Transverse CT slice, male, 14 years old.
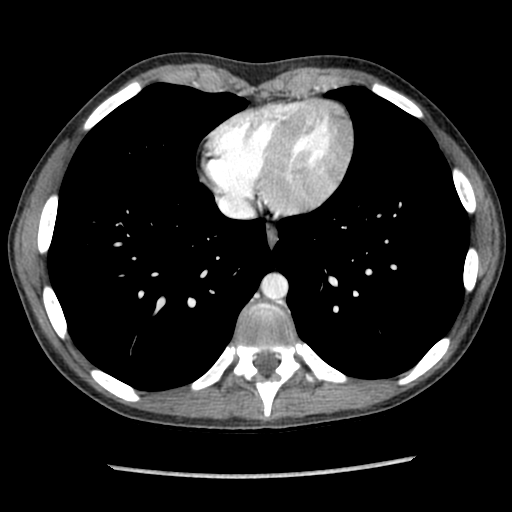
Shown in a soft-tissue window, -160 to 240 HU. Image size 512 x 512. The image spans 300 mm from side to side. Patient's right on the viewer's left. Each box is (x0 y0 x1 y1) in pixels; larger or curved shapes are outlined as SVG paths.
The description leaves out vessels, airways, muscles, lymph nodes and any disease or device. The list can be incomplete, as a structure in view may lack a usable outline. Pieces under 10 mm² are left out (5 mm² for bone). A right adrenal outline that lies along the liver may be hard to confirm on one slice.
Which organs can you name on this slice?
Right lung, heart, spinal canal, esophagus and left lung.
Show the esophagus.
At (265 222 275 235).
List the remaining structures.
- Right lung: outline M158 83L187 86L208 94L227 92L246 101L242 109L201 138L195 149L193 165L197 180L211 194L217 209L225 217L263 222L270 252L266 259L268 271L239 310L231 337L210 367L196 379L182 385L166 389H139L95 365L74 342L50 280L48 251L58 215L60 188L79 145L111 112L146 87Z with a hole M162 294L166 297V304L151 319L149 316L155 300Z with a hole M189 295L196 299L194 308L185 303Z
- Heart: outline M308 97L338 103L349 118L352 151L338 185L319 205L299 214L275 216L264 212L244 219L223 213L214 193L198 174L197 156L203 139L217 126L247 108Z
- Spinal canal: outline M261 352H271L277 355L279 358V365L273 371L267 374L260 372L254 366V358Z
- Left lung: outline M349 86L364 88L386 100L417 119L429 131L447 163L455 193L467 218V250L461 271L463 296L455 318L415 363L388 377L348 375L325 361L299 335L288 304L290 283L272 263V251L280 239L278 223L316 210L339 188L348 171L356 140L354 123L346 104L330 93Z with a hole M324 268L338 279L336 288L326 282Z
- Skeleton: outline M53 197H55L57 201L53 230L49 245L45 250L41 251L38 248L37 241L39 222L44 206L47 201Z; outline M46 288H49L55 295L65 320V331L62 337L54 329L45 308L43 294Z; outline M135 82L139 85L140 88L135 94L117 105L94 124L89 127H86L85 123L89 117L102 103Z; outline M94 371H100L129 386L138 398L135 401H129L112 393L94 379L92 375Z; outline M239 346H243L246 348L252 347L257 349L252 354V364L256 369V372L253 375L247 378L243 373L237 374L234 371L235 367L239 362V356L235 353L233 355V358L223 370L217 380L199 389H195L193 387L194 382L202 377L217 362L227 348L233 347L236 349Z; outline M297 343L308 346L328 366L341 373L344 379L336 382L318 378L303 357L295 351L293 353V358L299 366L279 386L273 397L269 414L265 415L264 403L256 385L258 382L262 384L268 381L278 382L281 379V376L276 372V369L281 363V353L276 351L274 348H294Z; outline M375 84L383 86L403 96L414 104L419 109L421 114L419 116L414 115L380 94H378L373 90Z; outline M443 339H446L448 341V346L444 354L422 374L406 383H400L402 379L410 374L429 350L435 344Z; outline M455 170L460 172L467 179L471 186L475 199V207L472 211L466 209L460 199L454 182Z; outline M471 249L477 255L478 269L475 282L472 288L468 289L464 284V265L466 261V256Z
- Outer skin contour: outline M174 52L214 54L246 62L314 55L361 58L406 80L460 132L495 188L505 225L506 251L497 285L474 338L443 376L406 402L362 417L285 429H191L157 425L119 415L82 392L50 361L30 326L8 260V233L22 190L55 137L99 90L128 67L153 56Z